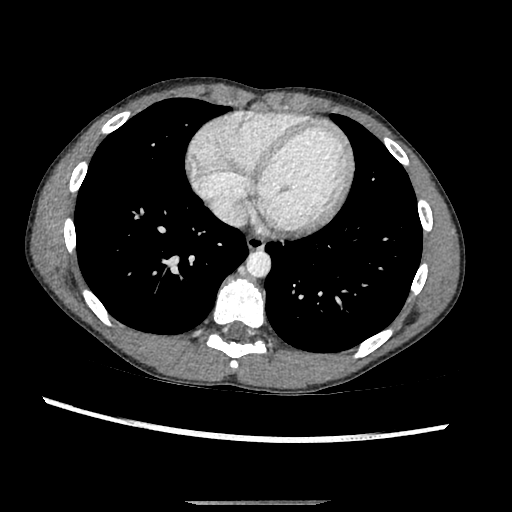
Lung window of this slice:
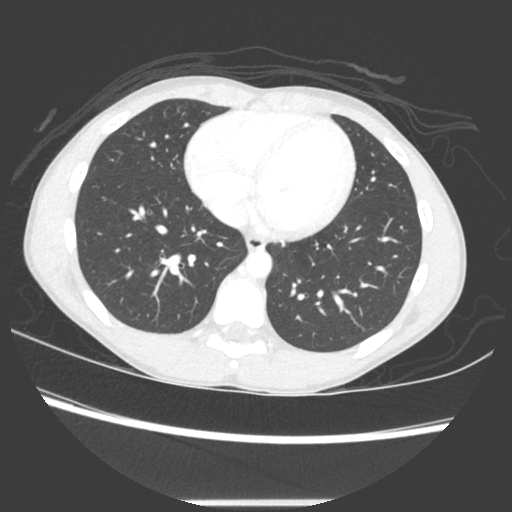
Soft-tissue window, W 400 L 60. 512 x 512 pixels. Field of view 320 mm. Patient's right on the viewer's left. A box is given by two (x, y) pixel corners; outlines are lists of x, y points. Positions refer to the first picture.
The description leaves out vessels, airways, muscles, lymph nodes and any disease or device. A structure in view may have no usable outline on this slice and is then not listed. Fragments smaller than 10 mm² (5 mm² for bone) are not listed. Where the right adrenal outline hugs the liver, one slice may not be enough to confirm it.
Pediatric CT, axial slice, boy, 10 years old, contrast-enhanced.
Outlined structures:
- Vertebral canal: outline (233, 321) (240, 321) (246, 327) (246, 333) (240, 339) (234, 339) (228, 335) (228, 326)
- Right lung: outline (171, 98) (190, 98) (227, 107) (224, 113) (204, 121) (190, 137) (183, 154) (183, 170) (191, 191) (202, 204) (219, 221) (243, 235) (247, 254) (223, 278) (209, 312) (196, 325) (180, 333) (153, 333) (117, 319) (86, 282) (78, 262) (74, 213) (92, 157) (105, 138) (153, 104) with a hole (140, 206) (145, 214) (140, 220) (135, 220) (130, 210) (138, 211) with a hole (157, 225) (162, 225) (167, 231) (161, 234) (155, 228) with a hole (175, 253) (180, 256) (178, 268) (185, 279) (180, 281) (167, 270) (154, 295) (155, 285) (165, 266) (159, 259) with a hole (191, 253) (196, 257) (192, 266) (187, 262)
- Left lung: outline (335, 114) (360, 124) (405, 171) (415, 195) (421, 225) (421, 256) (401, 308) (382, 329) (346, 349) (309, 351) (285, 341) (268, 318) (264, 285) (272, 269) (272, 257) (266, 246) (269, 242) (284, 246) (287, 242) (315, 234) (334, 219) (346, 202) (354, 181) (356, 160) (348, 136) (332, 118) with a hole (335, 293) (344, 303) (341, 311) (333, 298)
- Heart: outline (237, 109) (323, 116) (345, 134) (353, 154) (354, 174) (343, 204) (323, 227) (294, 240) (270, 240) (247, 234) (222, 221) (193, 191) (185, 170) (186, 150) (191, 138) (208, 120)
- Esophagus: outline (247, 236) (255, 236) (262, 238) (265, 241) (264, 249) (250, 251) (246, 241)
- Bone: outline (67, 219) (71, 220) (75, 231) (75, 244) (71, 251) (69, 251) (66, 247) (63, 234) (64, 223); outline (81, 162) (84, 162) (87, 167) (85, 175) (78, 188) (74, 191) (71, 191) (69, 188) (69, 180) (71, 177) (71, 173) (74, 168); outline (85, 290) (93, 294) (101, 303) (105, 309) (110, 325) (104, 323) (87, 304) (83, 295) (83, 292); outline (126, 111) (129, 112) (129, 115) (122, 124) (112, 131) (106, 133) (102, 131) (103, 125) (109, 119) (119, 113); outline (213, 334) (217, 335) (228, 344) (231, 342) (235, 342) (237, 344) (242, 345) (246, 343) (250, 343) (253, 345) (257, 341) (260, 341) (265, 346) (265, 351) (262, 353) (247, 353) (238, 358) (231, 357) (221, 350) (210, 347) (207, 344) (209, 337); outline (238, 279) (251, 283) (261, 295) (263, 320) (257, 327) (247, 325) (238, 319) (227, 323) (218, 323) (214, 319) (220, 291) (224, 286) (233, 280) (235, 281); (230, 360)-(237, 367); outline (385, 330) (391, 330) (391, 334) (381, 345) (362, 357) (355, 357) (360, 345) (365, 340); outline (384, 138) (389, 138) (405, 152) (408, 159) (407, 164) (400, 162) (390, 152) (385, 144); outline (423, 264) (427, 266) (427, 276) (422, 288) (417, 294) (415, 294) (411, 288) (412, 282) (418, 269); outline (420, 200) (425, 201) (432, 212) (432, 226) (430, 230) (424, 229) (420, 220) (420, 216) (418, 213) (418, 203)
- Body surface (skin): outline (193, 76) (223, 78) (257, 88) (328, 90) (367, 105) (386, 120) (429, 167) (459, 222) (465, 251) (463, 282) (454, 304) (443, 318) (419, 339) (346, 383) (304, 395) (278, 395) (223, 385) (197, 387) (162, 381) (130, 365) (66, 313) (40, 284) (26, 259) (26, 227) (42, 178) (68, 144) (106, 110) (153, 84)